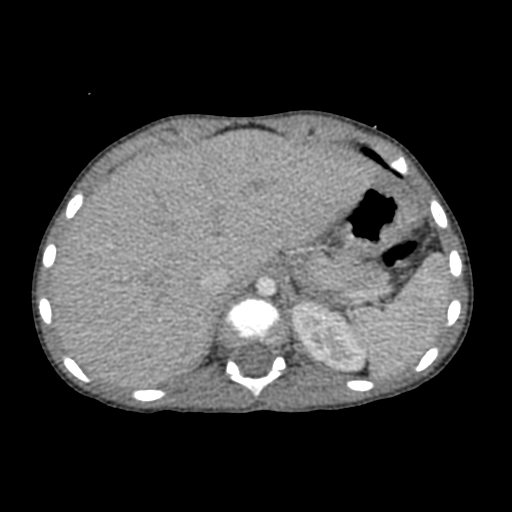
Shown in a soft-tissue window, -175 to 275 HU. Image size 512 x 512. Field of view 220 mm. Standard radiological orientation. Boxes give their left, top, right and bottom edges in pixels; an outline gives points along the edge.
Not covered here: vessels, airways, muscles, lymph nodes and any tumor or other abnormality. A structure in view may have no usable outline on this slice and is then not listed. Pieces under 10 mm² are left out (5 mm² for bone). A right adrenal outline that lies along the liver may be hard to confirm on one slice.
Axial CT image, 2 y, boy, IV and oral contrast given.
Anatomy:
Spinal canal: left=237, top=343, right=272, bottom=375
Liver: outline (237, 130) (314, 139) (357, 154) (379, 166) (383, 173) (347, 201) (319, 236) (305, 244) (272, 253) (252, 280) (221, 303) (212, 315) (206, 345) (190, 365) (148, 386) (125, 385) (94, 374) (66, 347) (53, 308) (56, 259) (70, 225) (102, 182) (136, 156) (157, 148) (202, 142); 90.1 cm²
Spleen: outline (433, 253) (444, 257) (449, 273) (447, 303) (441, 323) (425, 349) (409, 365) (391, 377) (377, 379) (372, 374) (368, 350) (355, 323) (365, 314) (388, 305); 11.9 cm²
Stomach: outline (389, 178) (397, 179) (409, 188) (418, 205) (417, 219) (400, 237) (375, 253) (358, 261) (339, 259) (333, 254) (330, 244) (330, 232) (334, 222) (366, 189); 9.0 cm²
Pancreas: outline (310, 252) (317, 252) (330, 259) (351, 264) (375, 261) (383, 268) (390, 281) (384, 287) (368, 291) (350, 293) (327, 291) (311, 283) (301, 271) (302, 260); 4.7 cm²
Large intestine: left=380, top=233, right=423, bottom=270; 1.9 cm²
Left kidney: outline (307, 301) (333, 310) (349, 323) (361, 342) (365, 354) (360, 369) (350, 372) (327, 365) (316, 359) (301, 343) (292, 327) (291, 318) (294, 307); 6.4 cm²
Bones: left=39, top=298, right=51, bottom=323; left=43, top=244, right=56, bottom=267; left=64, top=357, right=88, bottom=381; left=66, top=194, right=82, bottom=218; left=134, top=389, right=163, bottom=400; outline (278, 357) (283, 359) (285, 366) (278, 371) (280, 373) (279, 375) (265, 384) (257, 394) (245, 385) (232, 379) (231, 375) (226, 370) (228, 363) (231, 361) (237, 366) (239, 374) (242, 377) (258, 379) (265, 377) (271, 371) (273, 363); left=228, top=299, right=277, bottom=336; left=347, top=380, right=372, bottom=391; left=392, top=157, right=406, bottom=173; left=416, top=348, right=437, bottom=371; left=431, top=201, right=446, bottom=227; left=447, top=300, right=460, bottom=325; left=449, top=251, right=461, bottom=276
Skin surface: outline (296, 110) (338, 114) (383, 132) (412, 154) (443, 196) (465, 241) (473, 286) (467, 331) (448, 363) (430, 379) (403, 393) (362, 405) (317, 411) (139, 412) (107, 405) (71, 387) (54, 369) (41, 346) (34, 324) (31, 288) (36, 255) (44, 232) (79, 173) (111, 143) (161, 118) (181, 114) (253, 116)